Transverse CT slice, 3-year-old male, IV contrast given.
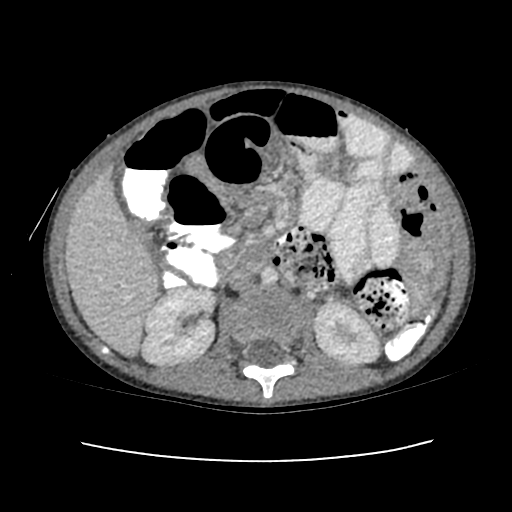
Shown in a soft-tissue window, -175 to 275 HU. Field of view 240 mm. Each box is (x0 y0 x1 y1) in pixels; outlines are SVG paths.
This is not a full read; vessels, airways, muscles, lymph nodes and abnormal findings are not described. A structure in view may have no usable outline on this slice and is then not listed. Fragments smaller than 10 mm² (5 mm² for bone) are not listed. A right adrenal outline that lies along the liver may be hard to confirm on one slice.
Outlined structures:
[{"structure": "liver", "location": ["outline M110 162L113 163L112 189L116 203L128 226L152 257L158 277L157 291L142 318L141 340L133 357L113 349L88 326L70 289L65 265V240L73 208Z"], "area": "24.3 cm²"},
{"structure": "large intestine", "location": ["outline M192 105L206 112L209 130L202 148L189 155L179 169L200 176L225 201L233 211L242 234L217 255L222 279L219 287L180 284L160 290L156 238L124 210L116 187V167L121 153L136 136L155 122Z", "outline M296 224H304L326 236L344 287L350 286L370 268L397 267L407 283L412 318L422 315L440 292L448 291L432 325L406 357L390 361L376 329L349 301L311 298L291 287L271 266L269 252L273 241Z"], "area": "49.5 cm²"},
{"structure": "right kidney", "location": ["outline M176 287H195L214 292L216 304L210 319L215 327V336L209 348L191 361L172 366L154 365L140 355V347L146 337L145 319L158 298L167 290Z"], "area": "10.7 cm²"},
{"structure": "small intestine", "location": ["outline M260 86L295 90L339 106L390 133L422 165L449 218L453 259L447 284L421 312L412 315L411 286L397 264L370 265L346 284L328 235L305 221H296L273 237L267 248L265 265L259 271L254 273L242 267H235L227 273L222 271L219 257L242 239V224L230 203L199 173L185 169L184 164L205 147L210 133L211 119L203 105L228 92Z"], "area": "75.8 cm²"},
{"structure": "spinal canal", "location": ["(247 338 284 367)"]},
{"structure": "left kidney", "location": ["outline M334 301L349 304L374 331L381 345V353L375 361L364 365H349L335 361L320 349L314 336V317L322 304Z"], "area": "7.2 cm²"},
{"structure": "bones", "location": ["outline M286 363L291 364L293 367V373L279 377L275 381L273 384L270 397L264 396L263 388L256 379L246 376L243 372V369L249 365H256L261 368L268 369Z"]},
{"structure": "skin surface", "location": ["outline M250 79L312 84L339 92L343 97L372 108L417 139L439 162L457 189L473 234L475 268L471 296L465 314L448 343L423 368L404 381L358 397L289 407L253 408L200 403L151 393L118 380L88 358L60 324L46 286L43 244L52 206L73 169L108 136L144 114L184 96L210 89L213 85Z"]}]